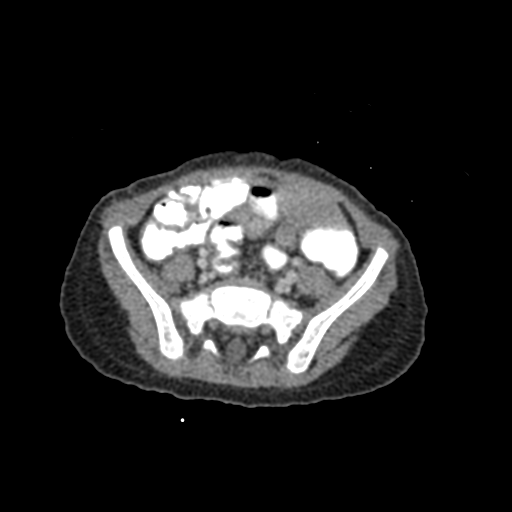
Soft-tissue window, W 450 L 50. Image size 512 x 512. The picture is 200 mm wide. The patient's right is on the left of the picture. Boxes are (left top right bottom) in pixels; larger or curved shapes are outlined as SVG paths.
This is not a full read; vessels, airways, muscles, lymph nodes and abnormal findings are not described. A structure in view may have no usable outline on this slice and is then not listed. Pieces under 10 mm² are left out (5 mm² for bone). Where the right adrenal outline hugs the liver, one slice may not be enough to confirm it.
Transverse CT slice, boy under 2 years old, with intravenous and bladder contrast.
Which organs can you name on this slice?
Small bowel and large bowel.
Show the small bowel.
Outline M244 174H259L325 196L338 206L347 224L304 227L297 236V249L290 252L267 237L253 241L248 239L243 223L233 217H205L185 227L149 217L153 205L174 188Z.
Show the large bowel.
Outline M209 218L212 219L205 233V241L202 245L187 247L157 263H150L140 255L137 237L140 227L147 219L172 228L183 229L191 224Z; outline M223 217L239 222L243 228L242 266L236 275L225 279L217 275L212 269L208 250V234L210 229L218 219Z; outline M254 182H265L273 187L277 205V219L275 221H268L266 219H263L254 214L248 208V192L250 186Z; outline M267 241H271L277 244L290 256L289 260L284 267L277 273L269 272L266 269L260 257V248Z; outline M316 226H350L354 231L359 249L357 261L353 270L341 281L334 279L321 265L310 262L298 249V239L302 231Z.
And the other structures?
Bone: outline M114 226L121 228L125 247L135 268L170 309L174 327L183 344L182 354L175 359L169 358L162 353L159 343L158 327L152 309L114 254L108 235L110 229Z; outline M222 286L261 290L270 297L272 303L280 300L290 309L300 312L302 318L291 329L283 343L278 341L276 330L269 323L248 327L224 323L211 317L203 322L198 333H193L180 304L201 293L206 294L207 299L210 300L211 293Z; (204 341 216 353); outline M379 247L388 255L373 283L330 324L306 368L297 373L291 371L287 367L288 355L302 338L310 320L341 299L351 289L372 261Z
Body surface (skin): outline M236 150L299 158L323 167L354 186L402 232L411 249L422 286L425 334L415 360L397 378L379 388L330 401L244 406L174 396L116 380L94 368L76 350L62 320L61 290L74 247L93 208L112 191L141 178L209 152Z